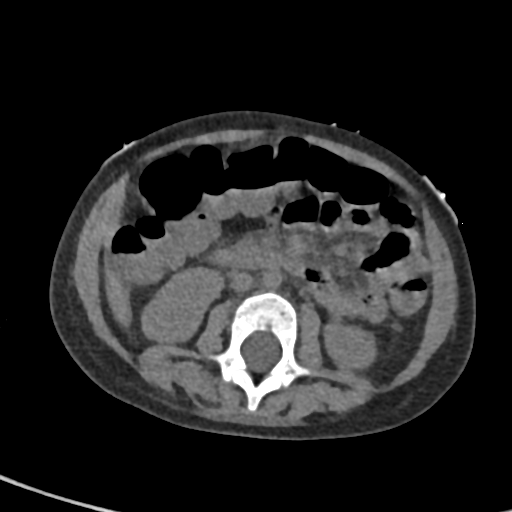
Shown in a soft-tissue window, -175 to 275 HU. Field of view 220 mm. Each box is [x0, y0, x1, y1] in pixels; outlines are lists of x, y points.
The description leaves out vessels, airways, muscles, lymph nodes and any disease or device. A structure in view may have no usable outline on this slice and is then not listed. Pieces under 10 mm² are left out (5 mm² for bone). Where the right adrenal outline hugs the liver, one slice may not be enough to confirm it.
Pediatric CT, axial slice, 3-year-old girl.
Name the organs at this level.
Spinal canal, liver, duodenum, small intestine, large intestine, right kidney and left kidney.
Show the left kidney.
At [323, 322, 377, 370]; 4.0 cm².
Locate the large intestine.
Outline 282,135 304,138 378,172 388,181 385,196 376,206 367,208 347,205 331,193 301,188 264,215 228,218 208,246 163,279 145,286 131,286 124,281 110,255 116,231 124,223 143,216 165,220 180,218 199,204 203,191 189,160 197,147 208,144 227,151; [388, 278, 429, 315]; 32.6 cm².
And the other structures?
Spinal canal: [242, 332, 279, 372]
Liver: [104, 210, 120, 249]; [105, 261, 127, 325]; 2.2 cm²
Duodenum: outline 229,247 262,249 282,254 296,262 301,267 302,273 301,275 296,276 283,268 250,268 225,265 216,263 212,259 212,255 215,251; 2.8 cm²
Small intestine: outline 173,151 181,151 187,157 201,194 199,201 191,210 177,217 165,218 146,208 138,193 137,179 143,167 150,160; outline 301,190 333,195 347,207 367,210 379,206 390,193 405,199 414,208 427,245 430,269 426,275 404,279 387,291 389,311 381,323 356,321 320,306 304,283 302,264 290,255 277,249 236,244 246,232 263,228 265,217; 33.8 cm²
Right kidney: outline 193,267 212,268 221,273 223,289 220,296 209,304 198,329 188,341 169,344 148,339 141,326 142,310 173,275; 8.0 cm²
Bones: outline 267,293 279,296 292,307 295,313 293,358 295,363 307,372 297,374 287,385 282,384 266,392 259,399 255,409 251,410 248,407 246,391 233,380 224,379 221,364 216,358 230,347 232,325 239,307 248,298 with a hole 269,319 273,325 272,330 281,342 283,353 271,375 254,387 244,371 245,364 239,347 249,333 257,328 263,329 264,323
Skin surface: outline 238,110 284,114 356,132 410,164 429,179 449,203 461,231 473,277 473,342 467,362 450,388 428,409 409,421 365,435 307,440 253,438 191,429 158,418 114,397 79,367 64,346 50,310 52,263 66,222 91,178 112,154 134,140 182,120